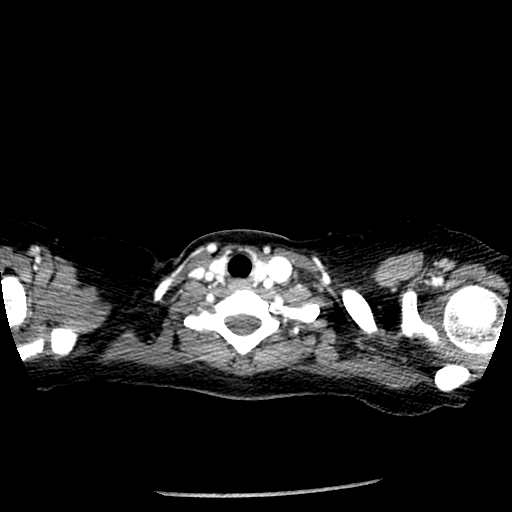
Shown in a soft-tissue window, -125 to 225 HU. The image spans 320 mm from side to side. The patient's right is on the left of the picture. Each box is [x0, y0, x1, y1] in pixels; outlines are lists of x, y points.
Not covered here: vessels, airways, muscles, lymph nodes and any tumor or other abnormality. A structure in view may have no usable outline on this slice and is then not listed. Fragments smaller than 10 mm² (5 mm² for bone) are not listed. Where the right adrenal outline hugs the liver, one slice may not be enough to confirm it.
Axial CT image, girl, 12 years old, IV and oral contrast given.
On this slice:
Spinal canal: [224, 313, 262, 336]
Esophagus: [232, 279, 249, 287]
Skeleton: [2, 277, 26, 326]; outline 39,339 43,341 41,351 36,352 32,355 31,354 25,358 22,358 19,348 27,344 31,344; [51, 329, 75, 353]; outline 243,289 252,291 269,306 274,301 289,308 301,308 306,304 316,304 319,313 313,321 306,322 285,316 281,312 275,313 269,310 268,313 279,322 277,329 243,354 217,331 205,328 196,329 184,324 184,320 188,316 198,316 204,311 214,314 216,312 215,306 218,303 237,290 with a hole 238,313 247,313 258,317 262,323 261,326 246,336 232,333 226,327 224,318; outline 345,290 355,291 367,303 375,324 376,328 374,330 369,332 366,331 350,315 343,301 343,292; outline 410,291 415,294 416,309 420,319 425,324 430,325 435,330 437,335 436,342 430,340 422,333 414,332 410,335 407,335 403,332 402,301 404,294; [435, 365, 469, 390]; outline 469,286 477,286 491,292 503,306 503,320 497,339 492,350 486,354 469,352 456,346 450,341 444,325 445,310 450,298 461,289
Outer skin contour: outline 11,220 34,222 67,238 118,238 138,244 161,257 177,254 206,234 234,228 302,239 355,232 402,220 429,221 468,234 510,255 510,298 493,351 466,399 455,407 420,415 393,415 355,399 332,395 237,400 182,389 120,383 74,383 44,389 36,384 22,360 1,299 1,225